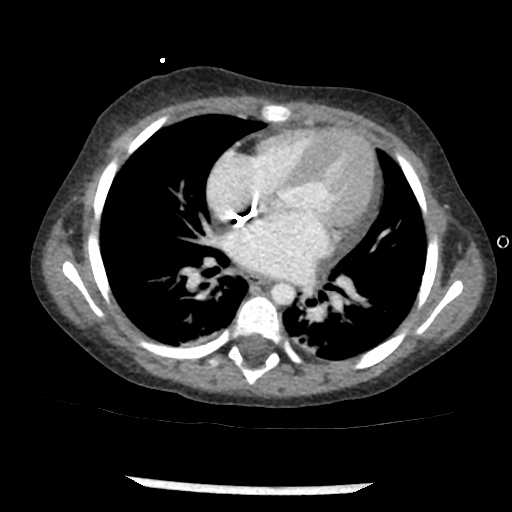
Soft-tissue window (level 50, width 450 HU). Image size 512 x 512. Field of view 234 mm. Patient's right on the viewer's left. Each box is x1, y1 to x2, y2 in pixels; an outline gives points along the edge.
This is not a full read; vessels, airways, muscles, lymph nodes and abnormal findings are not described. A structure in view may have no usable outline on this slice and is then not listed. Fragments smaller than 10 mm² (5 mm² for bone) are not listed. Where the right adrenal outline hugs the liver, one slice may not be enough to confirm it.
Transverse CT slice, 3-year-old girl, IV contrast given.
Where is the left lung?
At x1=284 y1=308 x2=298 y2=329; outline [381, 154, 389, 157, 401, 171, 419, 208, 425, 237, 423, 270, 409, 309, 392, 331, 366, 349, 335, 359, 327, 350, 331, 344, 326, 339, 316, 342, 312, 333, 318, 326, 328, 324, 336, 315, 341, 324, 355, 328, 357, 326, 348, 315, 351, 307, 363, 309, 369, 318, 380, 320, 372, 309, 376, 305, 371, 301, 375, 291, 372, 289, 369, 295, 363, 295, 343, 271, 341, 262, 366, 237, 384, 205, 386, 180, 379, 157] with a hole [400, 218, 400, 226, 366, 256, 374, 237].
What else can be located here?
Right lung: outline [210, 114, 259, 122, 262, 126, 236, 139, 211, 164, 203, 189, 206, 213, 196, 205, 193, 207, 201, 233, 181, 213, 188, 214, 188, 198, 184, 194, 186, 177, 179, 180, 176, 189, 164, 181, 161, 184, 177, 198, 178, 211, 171, 211, 194, 237, 175, 233, 170, 236, 217, 253, 203, 255, 197, 265, 182, 264, 174, 273, 136, 283, 139, 286, 164, 284, 166, 288, 162, 292, 166, 294, 183, 281, 186, 292, 176, 299, 191, 300, 193, 304, 183, 319, 172, 322, 174, 330, 180, 324, 189, 327, 194, 323, 196, 305, 209, 308, 211, 303, 218, 304, 226, 291, 232, 289, 230, 280, 242, 280, 247, 287, 228, 322, 224, 320, 218, 324, 212, 321, 209, 329, 202, 323, 186, 339, 173, 337, 170, 342, 161, 341, 141, 329, 114, 294, 102, 257, 104, 205, 116, 177, 145, 142, 160, 130]
Heart: outline [294, 120, 335, 124, 364, 136, 375, 151, 382, 180, 379, 208, 369, 227, 310, 287, 294, 285, 236, 262, 215, 237, 206, 197, 210, 171, 228, 148, 266, 126]
Esophagus: x1=247 y1=273 x2=272 y2=289
Bones: outline [67, 261, 75, 268, 89, 297, 100, 310, 102, 315, 99, 316, 91, 308, 89, 302, 82, 292, 64, 274, 62, 268, 63, 264]; outline [91, 235, 94, 236, 97, 241, 99, 254, 105, 272, 108, 287, 107, 299, 100, 291, 94, 279, 91, 269, 88, 253, 88, 241]; outline [112, 162, 115, 163, 116, 168, 111, 183, 107, 190, 101, 210, 98, 217, 96, 217, 93, 202, 97, 186, 103, 172]; outline [164, 117, 164, 122, 151, 135, 131, 152, 128, 151, 130, 143, 142, 131, 152, 123]; outline [225, 331, 228, 332, 226, 341, 213, 351, 197, 358, 174, 358, 163, 356, 150, 351, 141, 344, 142, 342, 145, 342, 148, 344, 170, 348, 189, 348, 204, 345, 211, 342, 217, 339]; x1=229 y1=347 x2=242 y2=366; outline [258, 296, 265, 298, 275, 308, 278, 321, 277, 334, 279, 336, 279, 339, 276, 342, 273, 339, 265, 337, 258, 332, 238, 333, 234, 335, 238, 324, 238, 316, 242, 307, 246, 302]; outline [273, 353, 276, 354, 278, 357, 277, 363, 265, 371, 252, 383, 250, 383, 244, 375, 242, 369, 254, 371, 264, 368, 266, 366, 266, 360]; x1=264 y1=106 x2=289 y2=121; x1=285 y1=342 x2=299 y2=362; outline [402, 333, 404, 335, 399, 344, 383, 359, 367, 367, 356, 367, 365, 354]; outline [398, 156, 401, 156, 411, 166, 419, 180, 425, 199, 425, 211, 420, 205, 402, 169]; outline [458, 280, 462, 284, 461, 292, 449, 301, 437, 313, 430, 324, 421, 333, 418, 333, 418, 328, 431, 315, 452, 284]; outline [434, 240, 437, 245, 436, 272, 430, 291, 425, 301, 420, 305, 419, 294, 421, 290, 424, 271, 426, 268, 428, 248]
Skin surface: outline [197, 66, 222, 68, 286, 84, 366, 90, 397, 100, 414, 111, 438, 141, 493, 248, 495, 289, 486, 313, 475, 328, 443, 355, 384, 391, 358, 399, 297, 408, 211, 404, 145, 387, 110, 370, 72, 339, 47, 312, 32, 282, 32, 249, 44, 215, 94, 124, 110, 104, 148, 78]